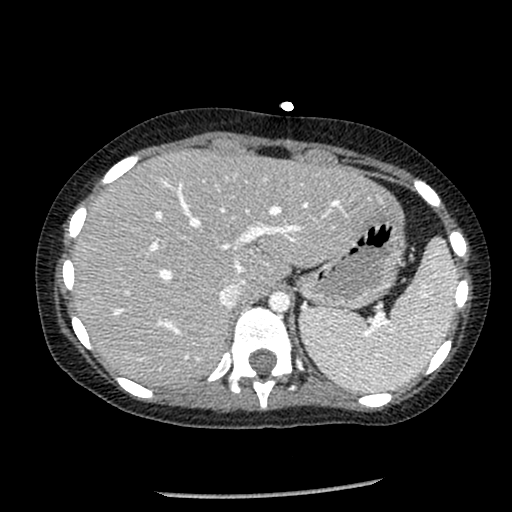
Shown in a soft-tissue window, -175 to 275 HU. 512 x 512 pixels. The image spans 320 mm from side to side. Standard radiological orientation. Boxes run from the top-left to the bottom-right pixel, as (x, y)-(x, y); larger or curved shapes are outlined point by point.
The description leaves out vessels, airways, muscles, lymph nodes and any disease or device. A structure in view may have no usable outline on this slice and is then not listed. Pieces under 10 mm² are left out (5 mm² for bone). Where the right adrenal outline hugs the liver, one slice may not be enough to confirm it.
Transverse CT slice, 12 y, female, with intravenous and oral contrast.
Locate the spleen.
Outline (433, 237) (441, 238) (446, 244) (455, 263) (457, 284) (449, 328) (427, 365) (409, 383) (390, 391) (352, 393) (334, 384) (306, 351) (299, 332) (300, 312) (312, 307) (339, 308) (357, 312) (372, 324) (384, 324) (412, 282) (425, 248).
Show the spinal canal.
At (248, 348)-(277, 374).
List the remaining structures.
- Liver: outline (198, 148) (304, 162) (356, 174) (392, 194) (401, 205) (403, 217) (370, 223) (337, 253) (312, 267) (301, 269) (292, 266) (287, 275) (234, 311) (221, 354) (209, 373) (181, 387) (153, 387) (121, 375) (92, 344) (75, 304) (73, 257) (90, 208) (101, 191) (159, 154)
- Stomach: outline (387, 220) (396, 221) (405, 238) (396, 282) (385, 295) (364, 307) (349, 308) (313, 303) (300, 294) (294, 282) (297, 276) (317, 269) (337, 255) (371, 224)
- Bones: (62, 260)-(74, 289); (69, 207)-(86, 237); outline (73, 317) (78, 318) (84, 326) (91, 346) (90, 348) (87, 348) (76, 335) (72, 325); outline (133, 156) (137, 157) (137, 160) (126, 172) (109, 183) (103, 182) (105, 175) (114, 165) (126, 158); outline (120, 377) (125, 378) (150, 390) (152, 393) (151, 397) (143, 398) (130, 393) (124, 389) (118, 382) (117, 378); outline (253, 308) (261, 308) (275, 315) (281, 315) (280, 319) (290, 344) (291, 371) (278, 376) (273, 375) (271, 371) (276, 364) (277, 357) (271, 350) (261, 347) (248, 356) (248, 363) (256, 373) (255, 375) (253, 377) (241, 376) (236, 381) (239, 388) (236, 393) (231, 389) (230, 376) (234, 368) (232, 360) (224, 374) (212, 381) (209, 381) (208, 378) (226, 352) (229, 353) (230, 358) (232, 357) (231, 350) (236, 324) (242, 312); outline (269, 380) (272, 380) (274, 383) (267, 396) (267, 403) (265, 407) (262, 407) (260, 405) (259, 398) (254, 389) (253, 384) (255, 381) (265, 383); (359, 393)-(391, 407); outline (416, 181) (424, 183) (433, 190) (439, 199) (438, 205) (432, 205) (418, 192) (414, 185); outline (448, 340) (450, 342) (450, 349) (447, 355) (434, 370) (429, 373) (426, 373) (430, 361) (436, 351) (445, 341); (449, 232)-(466, 256); (455, 280)-(468, 307)
- Skin surface: outline (203, 107) (264, 113) (288, 110) (300, 115) (347, 120) (377, 128) (414, 148) (465, 198) (479, 222) (487, 245) (491, 271) (489, 303) (477, 341) (461, 372) (424, 411) (390, 425) (330, 423) (260, 429) (186, 427) (123, 411) (79, 384) (56, 362) (44, 337) (35, 281) (38, 241) (55, 198) (90, 157) (125, 131) (161, 114)